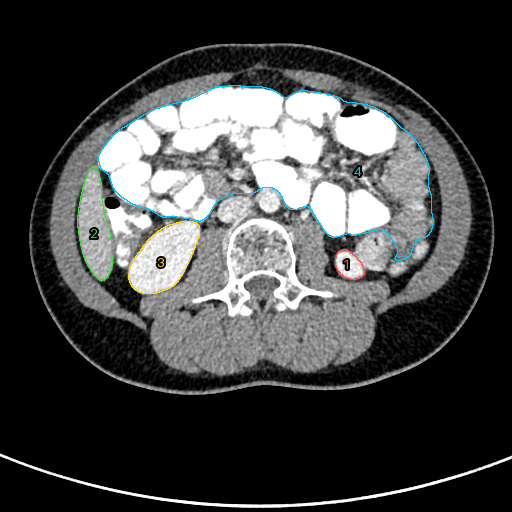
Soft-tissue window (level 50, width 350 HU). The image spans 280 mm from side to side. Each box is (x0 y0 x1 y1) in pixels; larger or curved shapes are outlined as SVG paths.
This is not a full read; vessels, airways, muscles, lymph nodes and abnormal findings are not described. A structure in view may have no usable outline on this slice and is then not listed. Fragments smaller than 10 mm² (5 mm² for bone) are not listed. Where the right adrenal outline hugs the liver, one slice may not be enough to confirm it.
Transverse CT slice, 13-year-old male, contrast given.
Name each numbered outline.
1: left kidney
2: liver
3: right kidney
4: small bowel
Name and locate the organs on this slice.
| Structure | Location |
|---|---|
| Liver | outline M92 166H95L99 173L102 204L111 239L112 266L108 276L101 281L93 274L84 259L77 227L82 187Z |
| Small bowel | outline M228 85L262 86L284 97L299 90L326 93L385 112L415 139L427 160L433 218L429 234L415 242L409 256L396 260L397 248L383 230L331 237L307 206L289 209L280 194L271 187L223 197L200 221L162 217L130 203L114 190L108 175L100 168L98 155L115 132L155 108L187 100L216 86Z |
| Large bowel | outline M104 190L110 191L132 206L149 211L153 216L154 229L152 233L141 243L125 268L121 267L115 260L114 237L104 203Z; outline M374 232H383L388 237L395 249L392 258L396 262L408 259L420 240L426 239L429 242V251L426 257L416 265L396 276L387 275L381 271L368 268L355 250L356 243L360 238Z |
| Right kidney | outline M180 221H193L199 225L197 242L182 275L173 286L156 293H142L135 290L128 279L133 259L153 234L169 224Z |
| Left kidney | outline M342 249L350 251L361 262L364 270V274L361 277L356 279H350L344 277L337 270L335 266V257L337 252Z |
| Bone | outline M262 218L277 223L290 236L297 280L307 288L330 292L331 296L308 294L300 299L295 308L286 306L281 310L277 306L284 302L273 293L280 281L275 276L258 273L243 283L250 295L242 304L251 311L247 315L239 312L230 315L228 305L219 298L195 302L196 298L219 292L227 285V246L230 236L248 220Z |
| Body surface (skin) | outline M231 42L308 44L376 66L422 96L449 123L471 153L485 181L493 211L491 263L469 316L428 359L380 381L346 389H298L262 384L201 395L166 393L126 383L101 371L68 342L50 316L34 277L28 230L38 187L52 159L74 129L103 100L145 70L186 50Z |